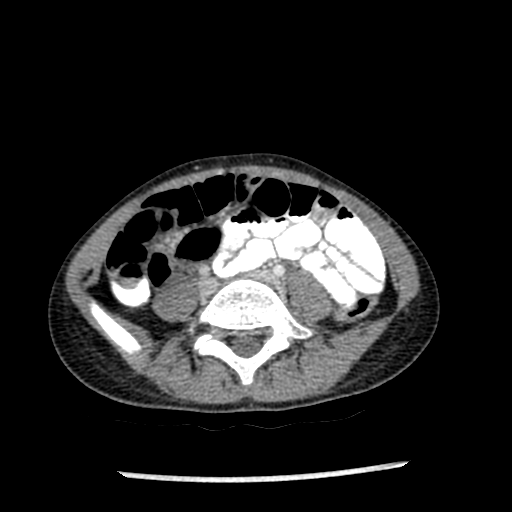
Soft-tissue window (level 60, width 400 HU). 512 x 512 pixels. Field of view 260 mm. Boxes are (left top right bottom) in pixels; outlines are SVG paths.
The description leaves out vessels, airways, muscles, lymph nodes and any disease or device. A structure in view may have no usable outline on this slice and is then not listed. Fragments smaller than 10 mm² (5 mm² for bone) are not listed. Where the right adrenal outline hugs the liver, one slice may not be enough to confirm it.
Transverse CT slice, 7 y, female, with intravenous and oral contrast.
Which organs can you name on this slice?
Small intestine and large intestine.
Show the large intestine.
Outline M363 295H375L377 299L376 305L368 314L361 319L344 324H340L334 320L333 314L335 311L352 307L356 302V298L358 296Z; about 1.9 cm² on this slice.
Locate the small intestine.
Outline M219 170L278 176L331 191L359 217L379 244L385 265L383 290L359 293L351 305L340 308L303 266L290 260H271L226 281H221L209 265L198 264L192 274L159 288L141 306L131 307L119 301L106 276L104 255L134 206L153 191Z; about 65.7 cm² on this slice.
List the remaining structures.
- Skeleton: outline M93 303L129 333L139 345V349L130 353L117 344L103 329L92 314L91 305Z; outline M239 279L266 285L282 301L295 321L311 332L305 337L289 336L287 347L273 353L259 365L248 384L242 383L239 374L220 357L201 354L194 347L199 337L209 334L237 356L249 358L273 335V328L269 325L232 329L200 319L201 313L214 296Z
- Outer skin contour: outline M249 153L278 154L305 162L374 202L403 228L427 261L438 292L437 324L424 350L402 372L373 389L287 411L205 414L146 409L119 403L85 386L61 361L48 326L50 292L70 249L111 207L167 170L197 159Z